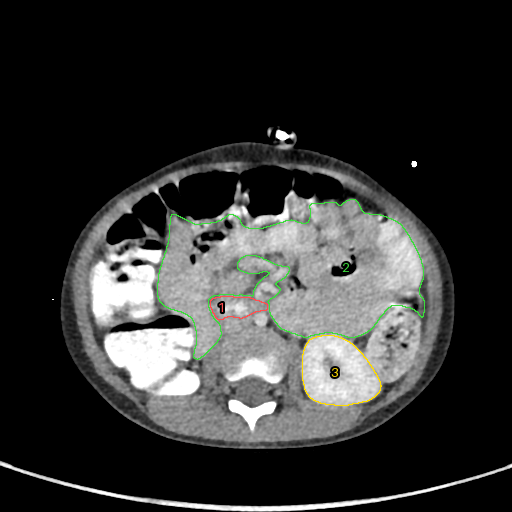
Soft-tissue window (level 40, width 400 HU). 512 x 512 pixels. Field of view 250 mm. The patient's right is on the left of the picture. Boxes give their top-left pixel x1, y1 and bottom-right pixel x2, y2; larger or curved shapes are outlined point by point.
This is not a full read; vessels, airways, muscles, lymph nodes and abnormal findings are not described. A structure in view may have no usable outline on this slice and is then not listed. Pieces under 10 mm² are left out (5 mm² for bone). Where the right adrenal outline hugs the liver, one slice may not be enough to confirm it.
Transverse CT slice, 5-year-old female, with contrast.
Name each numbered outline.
1: duodenum
2: small intestine
3: left kidney
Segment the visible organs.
Large intestine: outline [252, 164, 271, 164, 335, 176, 344, 183, 344, 196, 340, 200, 310, 201, 305, 221, 289, 217, 262, 226, 247, 225, 232, 212, 215, 220, 199, 222, 171, 212, 157, 268, 155, 296, 163, 308, 181, 314, 191, 322, 194, 343, 189, 366, 198, 374, 200, 385, 190, 395, 163, 395, 136, 388, 131, 375, 115, 366, 108, 357, 104, 348, 105, 332, 97, 325, 89, 302, 89, 269, 106, 230, 139, 198, 179, 176]; outline [395, 306, 411, 310, 417, 315, 421, 323, 420, 338, 417, 351, 405, 372, 393, 381, 384, 381, 365, 352, 377, 324]
Small intestine: outline [349, 199, 355, 199, 365, 213, 380, 214, 397, 221, 409, 235, 423, 266, 419, 288, 424, 300, 423, 316, 409, 307, 392, 305, 370, 330, 355, 337, 331, 332, 308, 337, 291, 333, 277, 325, 270, 315, 267, 301, 279, 291, 275, 283, 286, 275, 289, 268, 255, 255, 246, 255, 237, 263, 240, 270, 269, 273, 256, 285, 252, 296, 220, 294, 208, 300, 211, 314, 220, 325, 221, 335, 203, 356, 194, 358, 196, 331, 192, 319, 164, 306, 157, 296, 158, 273, 168, 242, 171, 214, 195, 224, 215, 222, 233, 214, 246, 227, 262, 228, 291, 219, 305, 223, 310, 216, 311, 203, 336, 202, 340, 205]
Duodenum: x1=210 y1=296 x2=267 y2=320
Spinal canal: x1=237 y1=378 x2=268 y2=406
Left kidney: outline [321, 335, 341, 337, 363, 354, 380, 381, 380, 390, 374, 397, 358, 403, 334, 405, 320, 403, 308, 396, 302, 380, 302, 354, 308, 340]
Skeleton: outline [232, 400, 236, 400, 251, 408, 259, 406, 266, 402, 272, 402, 274, 404, 274, 408, 271, 412, 260, 416, 256, 420, 254, 425, 251, 427, 240, 414, 230, 409, 229, 403]; outline [250, 359, 257, 359, 265, 362, 269, 368, 269, 373, 273, 376, 278, 377, 277, 381, 271, 382, 259, 375, 252, 373, 237, 379, 233, 379, 232, 377, 240, 370, 242, 364]
Outer skin contour: outline [239, 142, 315, 151, 359, 168, 406, 203, 428, 225, 445, 251, 454, 285, 453, 329, 447, 353, 435, 376, 409, 404, 366, 433, 322, 447, 288, 449, 234, 449, 175, 441, 136, 424, 113, 408, 85, 379, 68, 351, 60, 320, 60, 292, 70, 251, 87, 222, 115, 195, 149, 174, 203, 150]